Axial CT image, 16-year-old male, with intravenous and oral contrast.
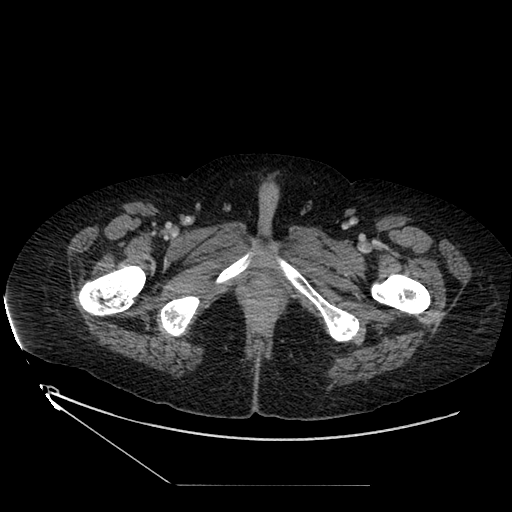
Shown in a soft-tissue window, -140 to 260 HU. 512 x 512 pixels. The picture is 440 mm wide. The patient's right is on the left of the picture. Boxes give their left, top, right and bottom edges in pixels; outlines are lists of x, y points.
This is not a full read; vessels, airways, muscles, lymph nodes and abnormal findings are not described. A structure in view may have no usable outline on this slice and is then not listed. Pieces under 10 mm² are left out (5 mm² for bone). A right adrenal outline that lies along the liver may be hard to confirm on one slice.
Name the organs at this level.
Right proximal femur, prostate, rectum and left proximal femur.
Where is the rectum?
At left=251, top=303, right=270, bottom=320; 2.0 cm².
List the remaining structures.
Right proximal femur: left=78, top=266, right=144, bottom=315; 16.7 cm²
Prostate: left=249, top=275, right=271, bottom=298; 3.2 cm²
Left proximal femur: left=372, top=274, right=430, bottom=313; 12.0 cm²
Other bones: left=160, top=296, right=199, bottom=335; outline (247, 254) (249, 254) (249, 263) (243, 271) (223, 282) (218, 281) (219, 275) (226, 268); outline (279, 260) (283, 260) (296, 269) (306, 282) (328, 303) (356, 318) (359, 322) (357, 334) (345, 341) (339, 341) (332, 337) (321, 312) (316, 305) (299, 291) (287, 278) (280, 267)
Skin surface: outline (250, 153) (300, 156) (327, 164) (351, 180) (376, 178) (407, 186) (441, 198) (480, 222) (511, 254) (509, 295) (499, 333) (487, 361) (450, 383) (359, 415) (323, 421) (263, 415) (221, 419) (193, 415) (141, 399) (81, 369) (45, 361) (21, 348) (4, 306) (4, 288) (20, 250) (44, 221) (70, 202) (117, 182) (153, 174) (188, 174) (217, 158)